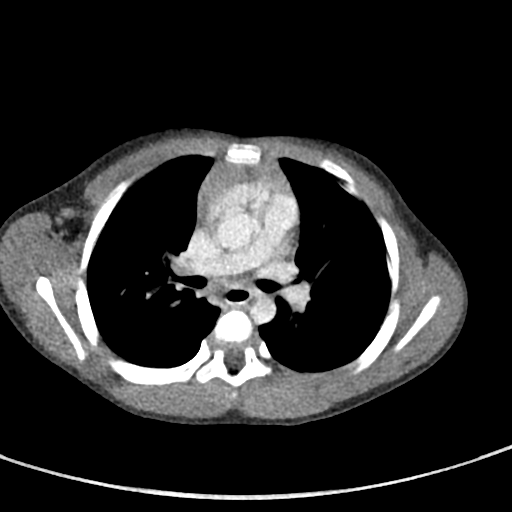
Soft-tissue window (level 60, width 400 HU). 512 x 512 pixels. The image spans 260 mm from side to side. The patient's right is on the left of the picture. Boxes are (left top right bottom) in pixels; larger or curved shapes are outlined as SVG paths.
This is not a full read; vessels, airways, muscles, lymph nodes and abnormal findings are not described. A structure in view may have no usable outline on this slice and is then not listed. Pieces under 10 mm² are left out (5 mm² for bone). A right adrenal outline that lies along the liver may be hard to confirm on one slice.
Transverse CT slice, male, 4 years old, contrast given.
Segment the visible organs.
Spinal canal: (224 347 245 370). Right lung at outline M182 159H200L209 165L195 193L193 228L184 249L174 252L164 245L162 247L158 257L167 277L163 282L147 287L143 297L149 300L162 288L172 286L177 292L191 291L197 300L204 299L218 313L191 358L168 367L142 365L115 351L101 333L88 292V267L108 220L123 198L164 166Z with a hole M179 297L182 302L168 309L166 306Z; 43.6 cm². The left lung is at outline M285 163L313 170L332 180L365 209L383 244L389 281L383 316L375 334L358 355L329 369H297L283 363L271 353L260 334L263 326L271 325L278 318L281 302L287 308L286 321L295 330L300 326L299 319L312 300L314 284L333 259L328 257L310 278L297 263L296 254L302 242V209L284 170Z; 39.4 cm². The heart is at outline M253 179L266 180L293 196L297 207L293 225L276 239L251 250L208 258L188 256L186 251L192 238L217 195L231 186Z; 15.2 cm². Thymus: outline M219 160L241 166H256L264 162L273 163L280 169L289 184L291 191H288L263 177L241 179L220 190L214 196L201 219L198 220V205L202 184L212 166Z; 5.0 cm². The esophagus is at (218 285 253 307); 1.6 cm². Bones at outline M40 277L47 278L51 284L57 308L78 339L84 352L83 359H80L78 357L73 344L62 327L58 318L48 303L37 292L36 282Z; outline M79 280L84 285L97 331L95 345H93L90 342L84 333L78 315L75 297L78 290Z; outline M122 183L126 184L125 188L98 232L91 247V251L85 267L80 270L84 246L94 218L110 194Z; outline M203 340H205L208 347L209 356L185 381H176L164 384L135 383L126 379L116 371L110 363L111 361H120L143 368H175L191 360L200 350Z; outline M248 347L252 348L255 357L265 367L269 368V372L261 376L251 377L236 386L217 376L212 377L205 382H201L197 379V372L214 358V353L216 350H221L223 352V364L225 366L227 374L232 377L236 376L246 364L245 349Z; (215 309 251 342); (227 144 259 163); (259 342 269 357); outline M325 160L340 167L347 173L352 180V185L355 190L354 192L349 190L350 184L346 179L334 174L321 165Z; outline M395 302L398 305V317L392 334L375 359L366 367L357 371L360 364L358 361L359 358L376 337L386 318L392 311L391 306Z; outline M381 220H384L390 227L397 244L398 279L397 286L395 289H393V280L389 270L388 263L391 262V259L384 239V234L380 222Z; outline M434 296H437L439 298V302L431 317L401 348L397 350L396 346L414 324L426 304Z. Skin surface at outline M178 127L237 134L315 136L352 148L375 163L445 245L461 270L467 290V311L463 326L450 348L429 368L402 385L337 415L297 425L191 426L138 417L105 400L39 354L1 313V220L62 184L121 142L146 132Z.